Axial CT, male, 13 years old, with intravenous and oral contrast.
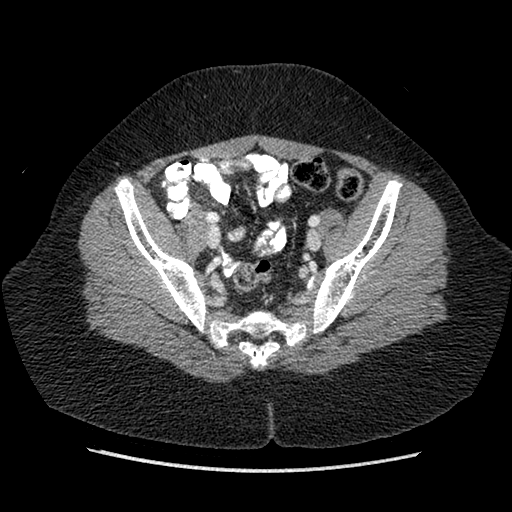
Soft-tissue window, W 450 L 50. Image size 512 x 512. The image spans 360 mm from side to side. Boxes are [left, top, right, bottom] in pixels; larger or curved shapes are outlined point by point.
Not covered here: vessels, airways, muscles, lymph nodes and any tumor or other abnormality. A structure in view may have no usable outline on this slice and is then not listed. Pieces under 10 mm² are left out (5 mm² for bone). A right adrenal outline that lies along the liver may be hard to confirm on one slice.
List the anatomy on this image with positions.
Small intestine: outline 249,153 266,154 279,163 285,162 287,164 287,183 291,188 291,193 287,199 283,201 273,200 267,206 261,207 258,204 255,190 258,174 253,167 223,176 224,181 231,189 226,204 220,203 204,183 191,182 189,179 193,173 194,165 197,163 210,164 224,159 236,159; outline 220,245 222,246 224,251 229,253 235,261 240,260 232,270 231,275 229,277 226,277 221,269 222,256 218,251; [227, 226, 245, 242]; [253, 217, 286, 256]; about 22.6 cm² on this slice. Large intestine at [160, 158, 191, 219]; [232, 258, 272, 292]; [289, 155, 330, 192]; [335, 167, 364, 202]; about 21.1 cm² on this slice. Skeleton at outline 124,179 127,179 133,186 136,205 148,233 157,246 169,256 182,260 192,269 205,302 202,331 180,309 167,288 163,287 164,284 157,270 131,238 115,190 120,181; outline 255,312 263,312 269,314 276,320 286,324 287,327 296,323 300,325 303,324 305,326 305,335 291,346 287,343 286,335 283,330 273,329 267,333 268,330 265,329 266,324 258,322 252,325 254,329 251,332 241,328 231,329 228,331 226,334 227,345 218,346 217,343 212,339 212,334 210,331 210,324 212,322 216,321 218,325 220,322 229,324 237,323; outline 240,342 247,342 258,350 261,346 265,345 268,342 275,342 279,345 279,347 265,359 266,363 264,365 258,364 257,366 255,366 251,362 252,358 240,349; outline 391,180 401,185 386,238 360,270 352,289 352,296 327,326 314,332 315,301 326,275 326,269 357,247 368,230 385,187. Outer skin contour: outline 276,62 317,68 360,93 441,166 477,220 510,246 510,294 493,349 476,384 446,413 424,425 360,445 323,450 275,444 246,451 168,445 113,433 56,410 41,394 20,354 2,298 1,281 44,230 62,186 78,163 155,91 179,76 203,68.